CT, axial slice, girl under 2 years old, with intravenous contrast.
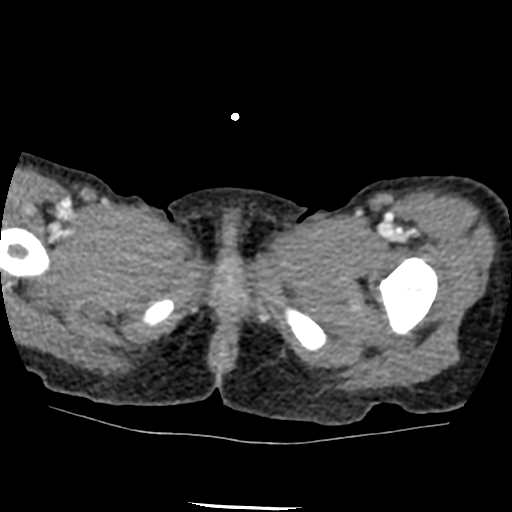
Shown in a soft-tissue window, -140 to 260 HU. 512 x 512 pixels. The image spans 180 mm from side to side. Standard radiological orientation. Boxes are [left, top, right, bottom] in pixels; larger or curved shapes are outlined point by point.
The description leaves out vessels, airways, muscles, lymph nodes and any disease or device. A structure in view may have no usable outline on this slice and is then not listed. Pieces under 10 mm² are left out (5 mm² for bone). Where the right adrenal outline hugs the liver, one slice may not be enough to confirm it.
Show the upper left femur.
Outline 411,258 423,261 432,269 436,277 436,291 431,304 419,321 409,331 398,333 390,324 380,285 396,268.
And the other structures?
Remaining bones: [0, 228, 48, 275]; [144, 299, 173, 325]; outline 288,310 294,310 307,316 322,330 325,336 325,341 321,346 315,349 308,349 301,343 292,330 292,327 288,323 286,313
Body surface (skin): outline 31,159 44,159 80,170 121,192 151,202 167,202 197,190 229,186 262,190 308,208 329,208 366,186 390,178 422,174 471,178 489,187 510,207 511,271 507,298 510,309 469,393 456,406 438,413 383,408 352,423 325,426 255,416 215,401 116,406 65,395 47,386 30,369 1,311 1,305 5,306 0,282 0,229 5,206 1,205 1,200 19,167